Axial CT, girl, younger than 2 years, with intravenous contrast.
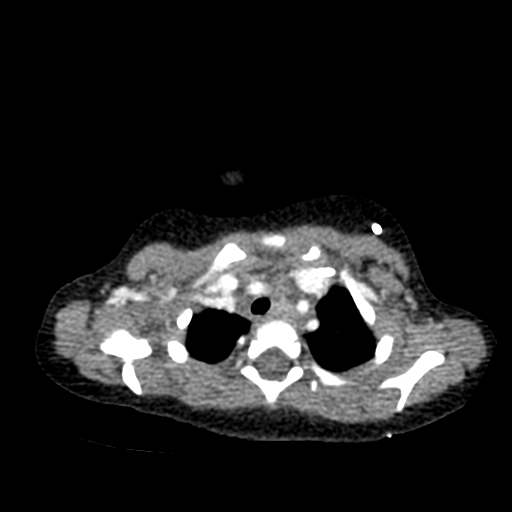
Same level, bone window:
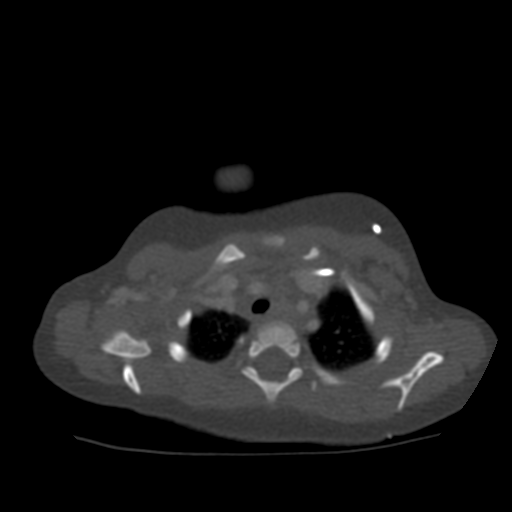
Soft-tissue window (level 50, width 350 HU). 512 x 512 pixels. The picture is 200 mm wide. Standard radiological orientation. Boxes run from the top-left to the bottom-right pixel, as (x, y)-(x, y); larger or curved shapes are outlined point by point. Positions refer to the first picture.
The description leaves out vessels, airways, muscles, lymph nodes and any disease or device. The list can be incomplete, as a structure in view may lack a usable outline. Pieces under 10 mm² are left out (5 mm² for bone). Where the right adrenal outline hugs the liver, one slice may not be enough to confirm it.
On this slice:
Right lung: (186, 309)-(249, 362); (252, 298)-(269, 313). Vertebral canal: (258, 351)-(287, 376). Esophagus at (272, 301)-(293, 316). Left lung at outline (336, 289) (346, 292) (350, 297) (373, 346) (369, 357) (340, 369) (322, 364) (313, 353) (309, 341) (310, 336) (322, 323) (319, 305) (331, 291). The bone is at outline (118, 330) (124, 330) (138, 340) (146, 340) (151, 349) (151, 351) (146, 356) (136, 358) (131, 361) (141, 390) (140, 393) (136, 393) (123, 380) (122, 370) (125, 361) (117, 355) (106, 353) (101, 348) (101, 345) (114, 332); (168, 340)-(186, 362); (177, 309)-(191, 328); (218, 246)-(243, 262); outline (246, 366) (251, 366) (254, 368) (261, 379) (268, 381) (283, 381) (287, 377) (289, 371) (294, 367) (301, 368) (302, 374) (296, 380) (281, 390) (273, 401) (269, 401) (261, 388) (242, 373) (242, 369); (248, 321)-(299, 358); (263, 235)-(284, 247); (306, 249)-(317, 258); (314, 366)-(343, 384); outline (352, 284) (359, 291) (361, 299) (371, 311) (373, 316) (371, 321) (364, 316) (356, 302) (352, 292) (354, 289) (351, 285); (376, 335)-(392, 363); outline (427, 351) (436, 351) (440, 353) (444, 359) (440, 364) (430, 368) (421, 376) (412, 386) (403, 406) (400, 409) (398, 409) (397, 405) (401, 397) (401, 390) (398, 387) (394, 386) (382, 387) (382, 384) (390, 378) (397, 377) (405, 373). Body surface (skin): outline (335, 192) (362, 194) (385, 206) (405, 230) (432, 291) (442, 300) (473, 312) (493, 331) (495, 346) (489, 361) (470, 396) (455, 412) (414, 431) (374, 443) (328, 445) (245, 441) (82, 399) (62, 389) (40, 369) (34, 357) (33, 340) (52, 295) (65, 283) (108, 262) (133, 230) (151, 214) (173, 206) (202, 212) (251, 212); (216, 166)-(251, 190).